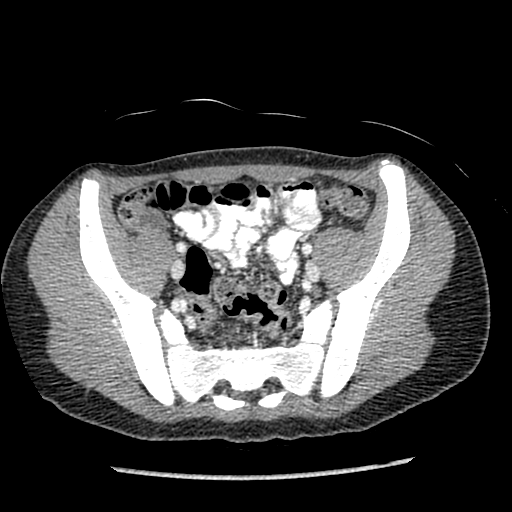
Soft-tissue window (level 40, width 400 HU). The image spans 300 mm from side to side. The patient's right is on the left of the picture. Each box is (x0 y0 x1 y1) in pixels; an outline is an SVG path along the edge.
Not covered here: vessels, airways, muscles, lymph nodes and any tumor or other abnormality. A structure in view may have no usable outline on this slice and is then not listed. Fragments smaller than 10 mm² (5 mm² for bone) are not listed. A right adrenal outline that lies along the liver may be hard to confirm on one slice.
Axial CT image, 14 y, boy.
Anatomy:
Large intestine: outline M149 184L153 186L152 193L141 209L137 228L135 230H130L121 223L117 214V205L121 198L130 190Z; outline M191 243L205 249L220 276L241 288L257 290L261 281L276 279L290 294L287 314L292 323L289 331L282 335L277 331L258 329L239 317H226L220 312L210 329L202 333L189 313L188 301L177 284L184 273L186 247Z; (317 183 369 219); 27.2 cm²
Small intestine: outline M168 179L179 180L190 187L207 185L213 191L229 182H242L251 187L263 183L276 191L281 185L310 181L322 220L296 243L300 260L291 283L280 281L270 257L262 249L264 241L276 230L272 221L265 235L247 253L245 267L242 268L223 265L203 244L187 238L169 215L158 233L141 232L140 220L156 183Z; 38.5 cm²
Bones: outline M84 179L98 184L100 220L118 273L132 289L148 296L155 304L152 308L153 322L159 333L167 369L170 367L167 350L173 345L167 341L160 326V316L166 309L181 324L186 345L195 351L264 350L298 345L305 319L327 300L331 306V323L321 345L323 359L308 392L302 395L294 393L277 376L271 375L258 387L243 390L233 388L225 378L218 379L193 402L185 399L172 385V402L166 405L158 400L137 373L115 309L83 264L79 245V198Z; (213 395 244 410); (259 392 284 407); outline M383 160L403 171L409 243L402 263L373 301L353 372L337 392L324 396L321 392L323 367L340 308L336 297L364 278L381 245L388 202L386 187L379 174Z
Skin surface: outline M249 146H289L342 156L388 153L401 156L421 169L464 215L481 252L489 290L490 321L487 343L476 367L441 395L378 425L363 431L324 437L251 443L147 441L91 425L58 409L43 396L28 372L1 298V258L23 219L68 174L86 164H137L188 152Z